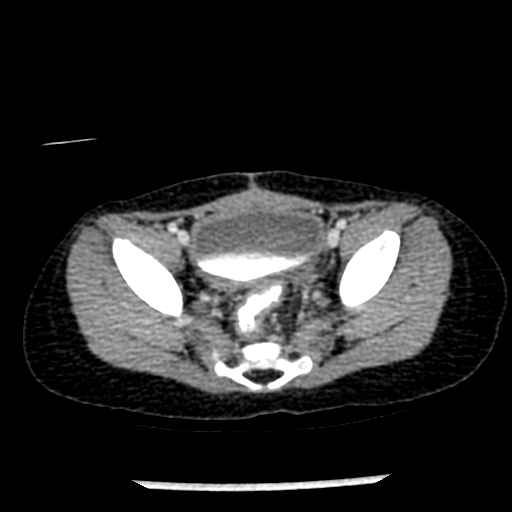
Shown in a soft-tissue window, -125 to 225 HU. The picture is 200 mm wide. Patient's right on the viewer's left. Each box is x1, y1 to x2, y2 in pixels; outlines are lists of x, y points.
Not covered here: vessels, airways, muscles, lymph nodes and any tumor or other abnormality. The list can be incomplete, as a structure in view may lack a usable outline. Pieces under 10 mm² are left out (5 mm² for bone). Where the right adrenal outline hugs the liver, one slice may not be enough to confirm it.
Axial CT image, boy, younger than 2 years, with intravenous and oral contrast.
On this slice:
| Structure | Location |
|---|---|
| Urinary bladder | outline [257, 208, 301, 212, 314, 218, 323, 233, 323, 246, 316, 261, 303, 269, 245, 284, 210, 281, 202, 277, 189, 249, 194, 222, 208, 214]; 12.8 cm² |
| Rectum | x1=231 y1=290 x2=269 y2=341; 2.2 cm² |
| Large intestine | x1=252 y1=281 x2=287 y2=307 |
| Bones | outline [117, 238, 128, 240, 150, 255, 171, 274, 179, 288, 182, 299, 181, 311, 178, 316, 165, 314, 155, 309, 128, 285, 113, 255, 113, 245]; x1=215 y1=361 x2=260 y2=389; outline [269, 342, 276, 344, 279, 347, 279, 352, 276, 357, 277, 360, 282, 359, 292, 363, 304, 356, 307, 356, 311, 360, 312, 364, 310, 369, 305, 373, 300, 373, 294, 376, 278, 387, 268, 387, 270, 383, 279, 379, 284, 374, 284, 372, 274, 366, 264, 367, 255, 365, 257, 363, 255, 361, 246, 358, 243, 349, 253, 344]; outline [386, 230, 394, 232, 399, 237, 397, 256, 388, 278, 369, 299, 357, 306, 347, 306, 342, 301, 339, 290, 346, 266, 360, 248] |
| Skin surface | outline [267, 170, 287, 170, 414, 192, 430, 198, 459, 217, 489, 249, 506, 286, 505, 306, 497, 336, 489, 354, 476, 370, 447, 389, 409, 401, 385, 405, 353, 404, 302, 414, 279, 412, 228, 420, 162, 417, 89, 405, 57, 395, 37, 381, 24, 357, 24, 312, 49, 256, 84, 213, 104, 202, 132, 198, 183, 180, 225, 172] |